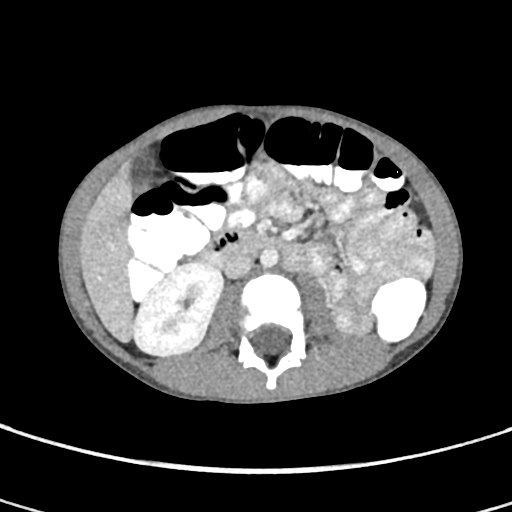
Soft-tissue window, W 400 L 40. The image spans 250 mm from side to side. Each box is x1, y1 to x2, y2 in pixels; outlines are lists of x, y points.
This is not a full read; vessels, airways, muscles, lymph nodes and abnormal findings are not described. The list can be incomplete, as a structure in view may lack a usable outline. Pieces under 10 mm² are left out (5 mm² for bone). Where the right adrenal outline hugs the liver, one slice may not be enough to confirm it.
Axial CT image, 5-year-old boy, with contrast.
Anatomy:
| Label | Position |
|---|---|
| Liver | outline [128, 158, 132, 200, 126, 238, 132, 254, 126, 265, 133, 322, 132, 336, 123, 342, 106, 328, 88, 295, 79, 244, 84, 222, 94, 202]; 15.8 cm² |
| Large intestine | outline [238, 111, 256, 114, 267, 121, 281, 116, 306, 116, 355, 128, 401, 166, 406, 174, 405, 180, 397, 189, 385, 190, 367, 185, 348, 192, 295, 176, 259, 155, 242, 178, 224, 185, 229, 195, 223, 224, 194, 255, 174, 266, 135, 303, 128, 271, 128, 262, 134, 254, 128, 240, 130, 206, 135, 195, 146, 192, 152, 183, 158, 141, 177, 128]; outline [403, 278, 415, 278, 424, 285, 427, 293, 425, 306, 414, 330, 407, 337, 398, 342, 386, 343, 377, 335, 376, 320, 371, 310, 372, 299, 380, 286]; 58.1 cm² |
| Gallbladder | x1=130 y1=149 x2=154 y2=192; 2.0 cm² |
| Right kidney | outline [189, 262, 211, 264, 223, 279, 203, 338, 196, 346, 181, 353, 146, 353, 138, 347, 133, 334, 142, 300, 173, 269]; 14.4 cm² |
| Duodenum | outline [223, 228, 236, 230, 248, 229, 263, 238, 277, 238, 290, 242, 292, 244, 292, 249, 285, 257, 282, 257, 276, 249, 271, 247, 259, 249, 255, 257, 244, 253, 234, 253, 226, 261, 221, 270, 209, 261, 197, 259, 196, 255, 212, 237]; 4.8 cm² |
| Small intestine | outline [258, 158, 294, 178, 310, 180, 349, 194, 366, 187, 393, 192, 408, 186, 413, 195, 410, 207, 419, 224, 434, 233, 435, 264, 428, 280, 424, 283, 415, 276, 405, 276, 382, 283, 369, 302, 375, 321, 373, 328, 362, 335, 339, 330, 326, 304, 322, 285, 306, 271, 286, 269, 279, 264, 281, 259, 292, 253, 296, 242, 306, 244, 323, 238, 335, 247, 343, 265, 349, 266, 346, 230, 330, 221, 316, 201, 310, 202, 294, 223, 266, 216, 242, 228, 225, 226, 230, 198, 227, 185, 244, 179]; 39.4 cm² |
| Bones | outline [265, 274, 282, 276, 294, 285, 299, 295, 300, 303, 297, 309, 302, 316, 304, 336, 305, 357, 299, 359, 300, 365, 289, 367, 279, 374, 272, 389, 266, 386, 268, 377, 264, 372, 252, 366, 245, 368, 238, 359, 242, 337, 246, 338, 253, 352, 270, 370, 274, 369, 291, 351, 293, 334, 289, 328, 271, 321, 264, 322, 251, 330, 247, 330, 244, 326, 243, 322, 250, 312, 242, 303, 243, 290, 248, 282] |
| Skin surface | outline [212, 106, 298, 106, 329, 110, 362, 122, 402, 144, 433, 173, 455, 213, 463, 258, 451, 308, 439, 330, 420, 351, 390, 373, 342, 393, 275, 403, 218, 403, 184, 399, 147, 385, 111, 361, 82, 332, 66, 302, 58, 269, 58, 238, 68, 201, 80, 181, 117, 148, 171, 118] |